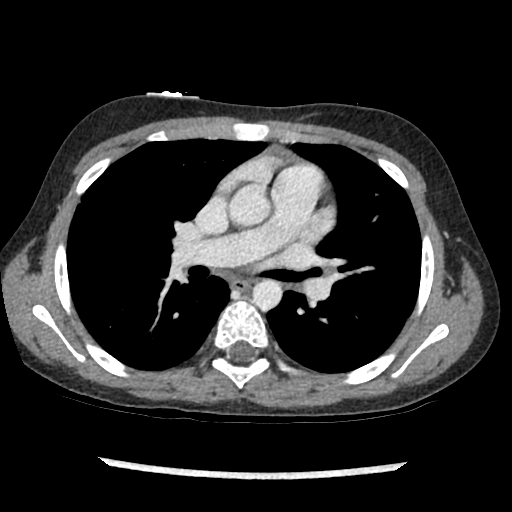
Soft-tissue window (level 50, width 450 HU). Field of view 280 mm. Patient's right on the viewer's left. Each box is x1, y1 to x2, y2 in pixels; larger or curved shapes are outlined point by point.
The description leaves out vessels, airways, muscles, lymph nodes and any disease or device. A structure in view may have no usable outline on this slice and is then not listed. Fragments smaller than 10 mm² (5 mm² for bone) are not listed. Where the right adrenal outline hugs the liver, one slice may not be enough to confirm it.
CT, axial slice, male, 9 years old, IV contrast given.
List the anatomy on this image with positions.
Right lung: outline [179, 140, 260, 142, 264, 147, 232, 167, 215, 184, 207, 200, 190, 219, 171, 221, 173, 233, 169, 236, 169, 268, 165, 277, 156, 278, 163, 280, 163, 285, 155, 303, 155, 317, 143, 334, 154, 338, 152, 332, 162, 314, 167, 293, 175, 282, 180, 287, 189, 284, 189, 270, 195, 266, 207, 270, 206, 278, 220, 278, 227, 285, 229, 298, 201, 344, 188, 357, 168, 367, 141, 369, 108, 352, 84, 324, 76, 308, 68, 276, 68, 235, 82, 197, 115, 162, 149, 142]; about 78.7 cm² on this slice. The heart is at outline [267, 155, 275, 155, 293, 164, 307, 161, 317, 166, 327, 178, 333, 194, 335, 221, 314, 243, 298, 240, 251, 263, 231, 267, 217, 265, 202, 247, 202, 237, 195, 224, 196, 216, 230, 172, 250, 158]; about 33.7 cm² on this slice. The spinal canal is at x1=228 y1=340 x2=254 y2=361. The esophagus is at x1=230 y1=279 x2=248 y2=291. Thymus: outline [274, 142, 302, 158, 302, 161, 298, 163, 293, 162, 275, 153, 268, 153, 255, 157]; about 1.2 cm² on this slice. Left lung at outline [297, 144, 342, 146, 380, 168, 403, 189, 419, 230, 419, 284, 411, 312, 393, 340, 376, 357, 345, 371, 319, 371, 297, 361, 280, 346, 268, 322, 268, 313, 288, 291, 304, 296, 305, 304, 295, 309, 299, 316, 303, 316, 320, 302, 325, 302, 332, 295, 332, 287, 340, 280, 377, 269, 374, 264, 367, 263, 344, 271, 342, 267, 350, 262, 348, 257, 327, 257, 319, 252, 320, 244, 338, 226, 338, 192, 330, 174, 317, 161, 300, 154, 294, 148] with a hole [319, 315, 327, 316, 329, 323, 319, 322, 316, 319]; x1=276 y1=269 x2=320 y2=281; about 58.1 cm² on this slice. The skeleton is at outline [38, 304, 43, 306, 47, 310, 55, 325, 67, 342, 77, 353, 81, 354, 84, 357, 83, 361, 80, 361, 70, 351, 63, 340, 52, 327, 34, 315, 32, 312, 32, 308]; x1=54 y1=245 x2=69 y2=312; outline [105, 159, 109, 159, 109, 161, 103, 171, 82, 192, 78, 193, 76, 191, 76, 188, 82, 176, 93, 165]; outline [88, 344, 103, 350, 117, 360, 123, 366, 123, 371, 126, 375, 116, 375, 104, 369, 89, 353, 87, 349]; x1=148 y1=131 x2=166 y2=139; outline [219, 358, 223, 359, 234, 367, 248, 368, 259, 359, 265, 359, 268, 365, 261, 372, 252, 376, 240, 388, 231, 378, 214, 367, 212, 364, 213, 361]; x1=216 y1=301 x2=267 y2=347; x1=234 y1=124 x2=268 y2=140; outline [390, 354, 393, 354, 393, 359, 376, 376, 361, 383, 354, 384, 348, 383, 346, 381, 349, 374, 355, 370, 383, 356]; outline [380, 159, 386, 160, 394, 164, 402, 172, 407, 180, 408, 184, 406, 187, 402, 186, 384, 170, 379, 164, 378, 160]; outline [440, 324, 445, 324, 447, 326, 447, 335, 441, 339, 430, 343, 423, 348, 411, 360, 400, 374, 393, 377, 392, 374, 403, 365, 433, 330]; x1=418 y1=236 x2=434 y2=313. The outer skin contour is at outline [153, 92, 175, 92, 254, 106, 358, 105, 390, 112, 417, 127, 445, 161, 495, 278, 499, 319, 495, 335, 481, 359, 446, 388, 411, 405, 376, 413, 328, 417, 239, 417, 123, 407, 63, 389, 31, 369, 18, 349, 1, 301, 1, 244, 28, 212, 52, 160, 73, 128, 108, 102].